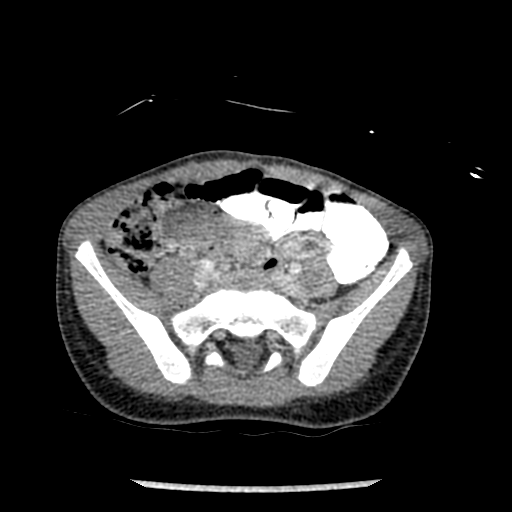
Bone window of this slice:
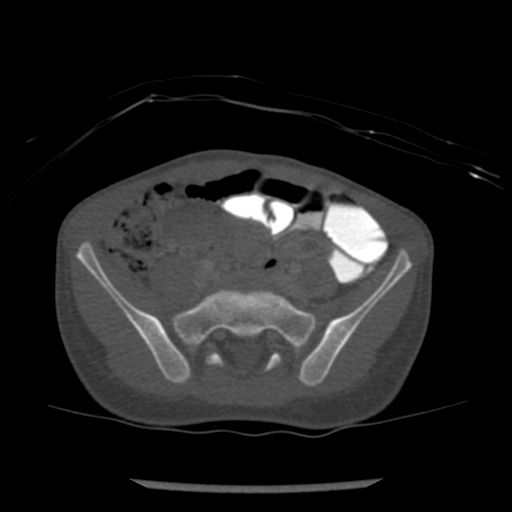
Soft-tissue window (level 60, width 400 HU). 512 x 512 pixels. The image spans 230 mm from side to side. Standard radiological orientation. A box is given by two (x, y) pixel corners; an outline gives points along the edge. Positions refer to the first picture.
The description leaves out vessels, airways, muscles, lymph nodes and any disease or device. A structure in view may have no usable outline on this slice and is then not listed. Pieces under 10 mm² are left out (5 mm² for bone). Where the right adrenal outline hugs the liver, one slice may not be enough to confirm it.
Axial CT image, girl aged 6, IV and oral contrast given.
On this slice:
- Small intestine: outline (245, 167) (320, 185) (346, 195) (384, 229) (389, 239) (387, 257) (367, 278) (347, 288) (338, 284) (327, 267) (303, 261) (316, 256) (321, 250) (319, 241) (311, 236) (278, 241) (254, 258) (250, 270) (215, 259) (176, 257) (164, 233) (163, 221) (169, 210) (184, 199) (184, 187)
- Large intestine: outline (162, 181) (176, 186) (186, 199) (173, 206) (161, 218) (161, 229) (164, 237) (171, 243) (171, 249) (152, 266) (147, 276) (132, 277) (115, 267) (107, 257) (104, 250) (104, 232) (119, 211); outline (301, 238) (315, 238) (319, 240) (322, 244) (321, 250) (317, 254) (309, 257) (290, 259) (279, 267) (273, 269) (255, 269) (253, 267) (253, 260) (271, 248) (287, 240)
- Bones: outline (86, 241) (90, 243) (99, 264) (113, 286) (138, 309) (156, 316) (170, 340) (187, 360) (190, 375) (183, 383) (175, 383) (165, 378) (149, 348) (121, 308) (75, 256) (80, 245); outline (220, 289) (244, 293) (269, 290) (283, 296) (298, 309) (313, 314) (315, 328) (299, 348) (271, 328) (265, 328) (254, 336) (240, 336) (219, 327) (196, 345) (185, 343) (174, 329) (172, 318); (206, 351)-(222, 365); (265, 352)-(281, 370); outline (402, 248) (412, 263) (409, 270) (363, 317) (336, 356) (323, 380) (315, 385) (304, 384) (298, 378) (301, 363) (318, 344) (327, 324) (330, 320) (355, 309) (380, 285)
- Skin surface: outline (212, 150) (288, 158) (326, 170) (402, 206) (425, 226) (432, 245) (427, 325) (401, 386) (375, 414) (355, 424) (333, 429) (256, 421) (152, 427) (108, 410) (94, 398) (78, 376) (62, 340) (55, 301) (57, 244) (64, 221) (81, 202) (110, 185) (177, 158)